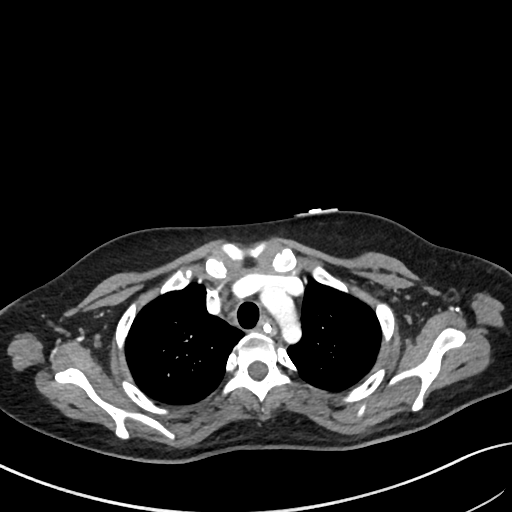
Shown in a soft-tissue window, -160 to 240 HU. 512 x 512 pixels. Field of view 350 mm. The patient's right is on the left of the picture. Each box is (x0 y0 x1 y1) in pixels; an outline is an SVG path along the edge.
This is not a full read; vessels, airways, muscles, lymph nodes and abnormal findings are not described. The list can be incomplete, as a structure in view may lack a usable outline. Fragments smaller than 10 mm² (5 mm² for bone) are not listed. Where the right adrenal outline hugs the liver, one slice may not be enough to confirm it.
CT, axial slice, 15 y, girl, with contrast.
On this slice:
- Right lung: outline M192 282L204 286L205 305L210 314L233 323L240 305L252 302L257 306L259 316L255 325L247 329L233 347L225 363L223 378L209 395L195 403L169 405L150 398L137 386L126 362L124 346L136 315L148 302L167 292L181 290Z; area 48.9 cm²
- Vertebral canal: (248 361 268 380)
- Esophagus: (256 316 278 336); area 1.5 cm²
- Left lung: outline M310 280L359 298L372 308L379 322L382 337L374 365L360 381L343 391H326L304 381L287 352L288 347L302 335L300 304Z; area 35.1 cm²
- Bone: outline M69 368H75L79 370L85 376L94 392L101 400L125 412L141 414L155 420L172 434L173 437L171 438L160 430L128 415L123 419V425L128 433V436L125 438L119 436L116 433L117 426L115 420L107 411L98 405L83 388L74 383H60L56 380L55 375L57 373Z; outline M132 305L135 306V314L121 346H119L116 340L117 327L123 315Z; outline M125 381L138 389L155 407L164 410L165 412L156 413L149 411L137 404L125 391L123 387V383Z; outline M178 271H180L185 278L186 277V279L188 280L187 283L181 288H174L162 292V287Z; (206 258 226 278); (223 244 241 259); outline M253 332L268 337L276 354L278 353V348H283L295 367V369H291L276 360L275 365L277 369L289 381L272 386L261 400L251 390L243 386L226 392L224 391L226 385L235 377L239 369L237 364L233 368L227 369L228 358L232 353L236 357L239 355L235 348L236 346L245 336Z with a hole M255 359L263 361L268 366V373L261 381H254L248 375L247 366Z; (251 245 263 256); (272 248 296 272); outline M318 267L336 280L341 282L346 287L347 290L345 291L332 285L318 281L314 276V271Z; outline M380 370H383V376L372 392L365 397L354 401L347 400V398L356 388L362 385L372 375Z; (376 304 393 339); outline M448 328L460 331L465 336V339L460 346L450 348L443 353L440 361L439 371L422 396L421 407L414 410L412 409V406L419 395L422 379L418 375H409L393 383H390V381L395 376L405 371L411 370L422 363L427 357L437 337Z
- Body surface (skin): outline M315 209L349 210L381 216L434 244L483 258L510 270L511 390L483 399L420 431L366 447L341 451L242 449L185 463H144L96 453L41 433L0 410L2 307L53 279L95 248L131 232L172 226L252 224L280 220Z